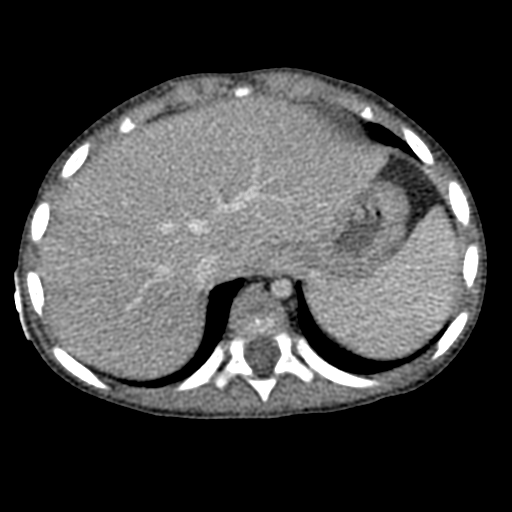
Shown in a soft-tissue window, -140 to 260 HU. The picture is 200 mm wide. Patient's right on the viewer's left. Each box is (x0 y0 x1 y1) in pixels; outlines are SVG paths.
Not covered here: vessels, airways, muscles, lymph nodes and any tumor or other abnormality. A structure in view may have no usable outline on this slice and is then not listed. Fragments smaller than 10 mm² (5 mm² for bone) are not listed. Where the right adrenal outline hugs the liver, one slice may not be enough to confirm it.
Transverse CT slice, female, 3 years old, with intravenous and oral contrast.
Structures:
Spinal canal: (246 339 276 371)
Right lung: outline M234 281L237 283V290L231 299L225 326L221 336L207 358L188 375L158 384V381L180 372L195 357L204 339L206 323L208 320V306L212 291L217 286Z
Left lung: outline M300 297L303 299L311 319L319 331L333 345L340 350L365 360H371L374 362H391L393 365L387 369L375 371L373 373H358L342 369L325 359L313 347L302 331L298 318Z; (371 124 408 150)
Liver: outline M236 97L267 98L312 108L345 133L384 151L387 160L376 175L346 194L321 232L299 241L264 244L256 251L249 273L214 284L209 291L197 348L177 370L162 377L130 379L84 363L55 340L44 314L40 247L60 196L72 178L115 140L189 108Z
Spleen: outline M440 205L445 209L455 235L459 279L455 303L436 333L419 349L397 359L368 357L331 337L312 313L304 289L366 277L380 271L400 251L421 221Z
Stomach: outline M377 181L389 182L403 191L407 212L401 237L374 269L360 275L329 279L266 275L262 271L259 263L265 251L318 240L329 231L351 199Z
Skeleton: (27 273 43 313); (31 204 49 239); outline M58 348L64 351L86 368L104 386L98 387L88 383L68 370L59 361L54 353V351Z; (62 145 87 176); (122 120 133 131); (182 347 222 388); (216 374 226 387); (227 340 251 374); (236 88 249 96); (250 379 275 400); outline M281 334L286 335L290 340V353L311 373L312 376L308 381H305L289 370H285L282 372H277L275 370L276 364L282 354L276 337Z; outline M300 340H302L319 358L329 365L352 376L368 380L371 383L362 386H350L337 383L324 377L312 368L299 352L297 347Z; (363 108 370 118); (404 130 432 162); (435 313 466 356); (448 182 469 223); (463 247 478 285)
Outer skin contour: outline M260 68H299L362 86L398 108L451 157L471 191L487 252L483 301L467 340L452 360L422 385L378 401L327 413L269 419L166 417L105 401L71 385L50 368L28 339L14 297V274L24 224L48 169L83 130L143 90L188 74Z